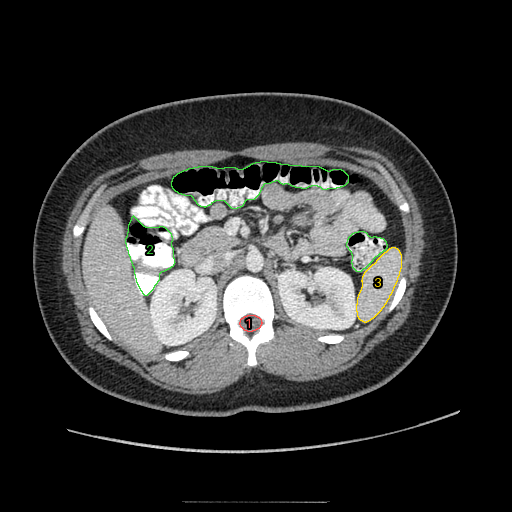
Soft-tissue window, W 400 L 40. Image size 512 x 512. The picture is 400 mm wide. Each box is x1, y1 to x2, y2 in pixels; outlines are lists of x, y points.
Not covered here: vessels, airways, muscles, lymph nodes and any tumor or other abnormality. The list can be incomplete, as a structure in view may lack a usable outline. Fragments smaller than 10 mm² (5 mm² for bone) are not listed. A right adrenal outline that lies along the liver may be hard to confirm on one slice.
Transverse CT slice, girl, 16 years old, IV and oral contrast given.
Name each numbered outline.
1: spinal canal
2: large intestine
3: spleen
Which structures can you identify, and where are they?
Liver: outline [105, 205, 114, 210, 121, 223, 133, 282, 145, 303, 153, 334, 161, 346, 155, 355, 130, 347, 112, 331, 85, 284, 82, 257, 86, 236, 95, 216]
Large intestine: outline [133, 215, 146, 227, 165, 227, 172, 236, 171, 245, 175, 262, 173, 266, 159, 274, 159, 280, 147, 295, 142, 293, 136, 282, 134, 268, 125, 243, 128, 224]; outline [260, 161, 319, 166, 328, 171, 341, 169, 348, 175, 348, 182, 340, 187, 322, 189, 316, 185, 295, 187, 276, 180, 265, 183, 254, 199, 247, 199, 237, 208, 231, 208, 223, 200, 216, 200, 205, 207, 200, 206, 190, 195, 178, 193, 171, 186, 173, 176, 188, 168, 212, 166, 242, 169]; x1=346 y1=231 x2=387 y2=271
Small intestine: outline [151, 185, 160, 185, 170, 189, 202, 208, 206, 214, 215, 203, 223, 204, 230, 212, 217, 221, 202, 223, 193, 233, 181, 235, 176, 239, 167, 226, 163, 224, 148, 225, 132, 211, 133, 205, 138, 202, 143, 190]; outline [272, 184, 294, 193, 309, 189, 367, 192, 384, 217, 385, 227, 374, 233, 362, 228, 353, 230, 345, 239, 346, 253, 343, 255, 306, 254, 285, 260, 260, 240, 276, 234, 283, 227, 284, 235, 293, 247, 302, 237, 309, 238, 310, 227, 296, 225, 294, 218, 310, 208, 305, 204, 296, 204, 286, 209, 267, 206, 261, 194, 265, 187]
Right kidney: outline [180, 269, 191, 270, 197, 278, 208, 276, 214, 281, 217, 290, 216, 314, 209, 328, 200, 335, 182, 344, 166, 345, 160, 341, 154, 330, 150, 315, 150, 301, 161, 281, 171, 272]
Duodenum: x1=180 y1=241 x2=201 y2=267
Pancreas: x1=195 y1=227 x2=238 y2=251
Spinal canal: x1=239 y1=315 x2=262 y2=331
Left kidney: outline [327, 266, 345, 272, 353, 284, 355, 319, 350, 327, 344, 329, 315, 328, 299, 323, 286, 313, 280, 298, 277, 279, 282, 272, 297, 270, 311, 278, 319, 269]
Left adrenal gland: x1=282 y1=263 x2=293 y2=266
Spleen: outline [391, 247, 397, 248, 401, 254, 401, 268, 397, 281, 381, 310, 373, 318, 364, 322, 358, 318, 356, 311, 357, 297, 362, 286, 362, 276, 364, 272]
Bones: x1=74 y1=226 x2=83 y2=235; outline [90, 308, 93, 309, 102, 321, 106, 327, 110, 338, 104, 335, 94, 324, 90, 316]; x1=166 y1=350 x2=188 y2=361; outline [242, 276, 261, 280, 269, 290, 273, 304, 274, 316, 271, 321, 273, 336, 270, 340, 257, 346, 255, 365, 249, 365, 247, 362, 247, 348, 229, 334, 230, 325, 224, 315, 223, 306, 226, 288, 234, 280] with a hole [247, 313, 258, 315, 264, 322, 250, 340, 237, 323]; x1=318 y1=335 x2=343 y2=343; outline [402, 279, 405, 280, 405, 289, 400, 300, 393, 308, 390, 309, 395, 292]; x1=400 y1=203 x2=408 y2=210
Skin surface: outline [245, 92, 293, 92, 349, 102, 388, 121, 420, 150, 445, 189, 455, 221, 457, 263, 445, 310, 427, 342, 397, 375, 372, 391, 339, 403, 287, 413, 245, 411, 220, 417, 199, 417, 168, 413, 118, 399, 89, 384, 69, 366, 44, 323, 32, 262, 36, 223, 44, 198, 74, 151, 108, 124, 159, 104]